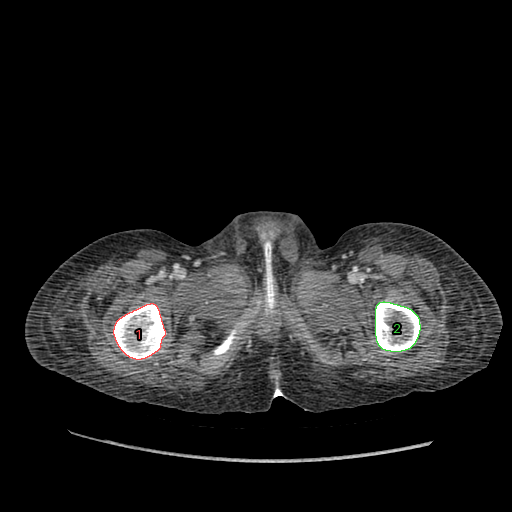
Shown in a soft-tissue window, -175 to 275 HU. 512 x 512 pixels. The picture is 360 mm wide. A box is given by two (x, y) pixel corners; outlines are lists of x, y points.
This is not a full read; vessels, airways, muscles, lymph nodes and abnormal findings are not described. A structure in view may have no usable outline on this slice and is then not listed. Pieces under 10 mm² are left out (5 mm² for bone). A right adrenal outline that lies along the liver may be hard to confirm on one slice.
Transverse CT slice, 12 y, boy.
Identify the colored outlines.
1: upper right femur
2: upper left femur
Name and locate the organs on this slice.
| Structure | Location |
|---|---|
| Upper right femur | (113, 303)-(165, 359) |
| Upper left femur | (375, 301)-(420, 351) |
| Body surface (skin) | outline (260, 211) (284, 212) (298, 217) (324, 246) (332, 244) (356, 226) (374, 222) (408, 224) (435, 235) (479, 275) (495, 299) (501, 324) (488, 360) (478, 371) (444, 389) (417, 391) (368, 405) (309, 411) (279, 399) (261, 411) (196, 413) (110, 397) (44, 367) (31, 354) (25, 335) (30, 306) (50, 275) (85, 246) (110, 234) (128, 230) (156, 230) (186, 244) (199, 244) (236, 217) |